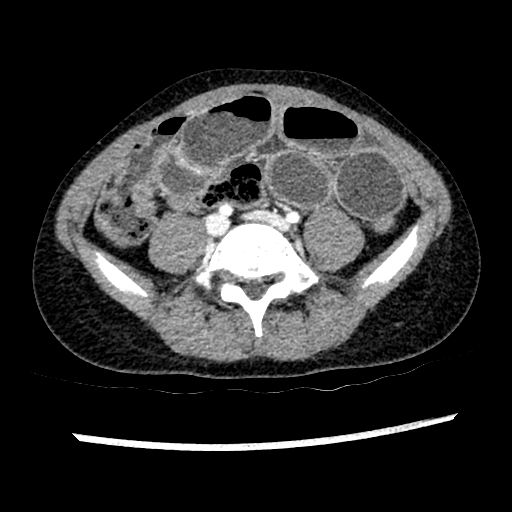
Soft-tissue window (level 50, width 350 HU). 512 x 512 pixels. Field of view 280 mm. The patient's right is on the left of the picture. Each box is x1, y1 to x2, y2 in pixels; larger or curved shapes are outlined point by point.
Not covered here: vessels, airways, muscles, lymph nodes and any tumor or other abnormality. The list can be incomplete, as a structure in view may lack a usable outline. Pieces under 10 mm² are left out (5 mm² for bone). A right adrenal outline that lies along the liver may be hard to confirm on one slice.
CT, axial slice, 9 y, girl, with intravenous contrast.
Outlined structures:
| Label | Position |
|---|---|
| Small bowel | outline [248, 94, 263, 94, 281, 107, 292, 103, 313, 104, 331, 107, 348, 115, 362, 131, 363, 146, 381, 148, 397, 164, 408, 192, 402, 206, 393, 215, 371, 220, 347, 212, 333, 196, 312, 209, 294, 207, 269, 193, 264, 167, 255, 160, 239, 161, 204, 185, 193, 198, 197, 213, 172, 207, 157, 196, 154, 214, 143, 216, 136, 213, 135, 200, 130, 193, 101, 194, 104, 180, 112, 167, 155, 123, 169, 116, 190, 114] |
| Large bowel | outline [119, 194, 127, 194, 132, 198, 134, 212, 137, 216, 151, 218, 156, 223, 149, 236, 140, 245, 133, 248, 122, 248, 112, 244, 98, 231, 94, 222, 94, 212, 97, 202, 106, 196]; outline [243, 162, 255, 162, 262, 168, 266, 190, 266, 196, 262, 202, 249, 209, 240, 209, 228, 203, 222, 203, 208, 210, 199, 209, 195, 203, 198, 194, 233, 166]; x1=371 y1=218 x2=395 y2=234 |
| Bone | outline [97, 253, 139, 286, 146, 293, 146, 295, 143, 296, 132, 291, 124, 291, 114, 285, 99, 267, 96, 261, 98, 257, 96, 254]; outline [242, 225, 268, 226, 278, 231, 317, 277, 315, 282, 304, 289, 291, 290, 285, 297, 275, 297, 269, 302, 261, 319, 260, 336, 255, 334, 250, 315, 243, 306, 236, 301, 222, 299, 221, 289, 225, 284, 237, 286, 249, 299, 256, 301, 270, 286, 284, 279, 283, 271, 244, 277, 222, 267, 209, 272, 207, 285, 196, 278, 206, 270, 222, 239]; outline [415, 227, 417, 227, 416, 245, 405, 263, 387, 281, 375, 281, 363, 286, 365, 281, 399, 247] |
| Body surface (skin) | outline [221, 68, 303, 70, 342, 80, 383, 106, 445, 165, 471, 216, 479, 247, 480, 269, 469, 309, 440, 343, 410, 359, 382, 366, 298, 377, 224, 380, 112, 371, 81, 359, 54, 336, 36, 302, 32, 268, 44, 216, 62, 179, 98, 140, 152, 96, 183, 78] |